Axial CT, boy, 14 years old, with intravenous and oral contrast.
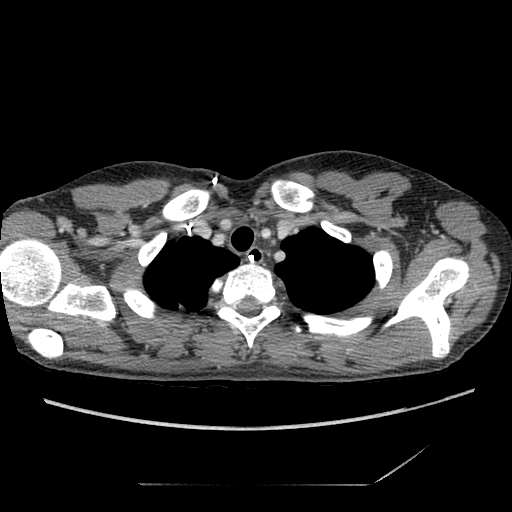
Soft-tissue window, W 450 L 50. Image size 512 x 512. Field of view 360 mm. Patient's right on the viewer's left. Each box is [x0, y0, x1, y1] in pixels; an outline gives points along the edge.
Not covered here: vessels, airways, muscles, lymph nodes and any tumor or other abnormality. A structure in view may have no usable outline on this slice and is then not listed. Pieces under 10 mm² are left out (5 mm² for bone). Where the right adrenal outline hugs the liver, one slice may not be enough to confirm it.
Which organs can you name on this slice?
Vertebral canal, right lung, left lung and esophagus.
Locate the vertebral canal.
Outline 247,296 256,299 260,305 258,312 254,315 244,314 239,310 239,303.
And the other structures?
Right lung: outline 185,236 196,236 216,248 228,250 238,258 238,263 213,279 207,288 205,303 198,309 190,309 180,302 174,309 169,309 148,292 144,277 162,249 168,243 175,244
Left lung: outline 309,228 322,230 342,244 362,250 371,259 373,282 369,290 348,307 330,313 317,313 299,307 292,302 284,280 275,271 276,266 286,259 282,242
Esophagus: outline 254,246 259,247 263,253 263,259 258,264 249,263 244,260 245,253
Bone: outline 28,239 40,242 52,250 59,261 61,270 57,288 47,300 35,305 17,303 6,297 2,289 1,253 11,244; outline 39,328 51,330 60,336 63,348 62,352 59,355 50,357 43,355 32,345 28,336 33,330; outline 69,283 80,287 103,286 107,290 115,309 114,316 109,320 99,320 88,315 72,315 49,309 48,306 50,302; outline 129,289 141,292 152,302 153,311 151,317 143,317 139,315 128,305 124,299 124,294; outline 162,232 166,234 165,242 153,258 147,264 142,265 138,260 138,254 141,247 144,244 150,242; outline 191,189 207,192 208,199 204,209 197,215 184,220 172,220 165,217 163,214 164,207 175,197; [212, 280, 221, 291]; outline 249,264 269,272 271,285 275,293 267,302 261,302 251,294 246,294 235,304 233,309 246,318 258,316 265,306 274,305 280,311 275,318 255,335 251,347 248,345 244,334 218,314 222,307 233,306 223,298 223,290 229,273; outline 277,181 294,182 308,188 313,194 306,200 312,203 311,207 307,211 298,212 288,210 279,205 275,201 272,192 272,186; outline 303,315 315,315 337,320 352,320 355,318 364,317 368,317 371,319 370,322 359,331 347,336 339,336 333,333 329,334 312,332 310,330 309,324 302,318; outline 324,220 331,223 334,226 346,230 351,236 350,240 346,242 329,234 324,230 321,225 321,223; outline 380,251 387,252 392,262 391,274 387,283 382,288 380,287 380,284 376,278 376,270 373,261 374,255; outline 445,258 463,261 468,267 468,277 459,289 448,294 443,301 443,309 450,321 449,348 446,353 437,357 432,354 429,329 420,317 410,316 395,323 386,324 396,315 403,299 428,275 439,260
Body surface (skin): outline 334,150 373,154 425,172 475,199 510,232 510,292 490,329 447,369 430,375 351,384 119,380 46,369 19,349 1,296 0,282 1,218 14,203 49,192 99,168 124,162 166,162 212,170 232,178 246,178 290,158